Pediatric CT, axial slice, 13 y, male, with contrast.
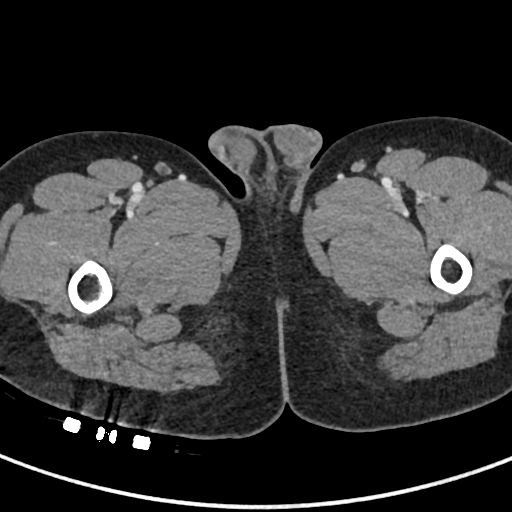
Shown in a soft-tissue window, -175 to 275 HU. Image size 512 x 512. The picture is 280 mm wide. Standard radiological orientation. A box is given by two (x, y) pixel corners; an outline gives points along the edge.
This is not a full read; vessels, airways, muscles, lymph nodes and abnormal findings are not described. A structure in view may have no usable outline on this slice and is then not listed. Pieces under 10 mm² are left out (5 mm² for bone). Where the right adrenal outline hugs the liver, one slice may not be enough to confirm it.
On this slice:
- Gonads (testes): outline (224, 129) (236, 132) (254, 143) (256, 147) (256, 155) (253, 164) (249, 168) (243, 168) (239, 165) (229, 151) (217, 141) (218, 134); (273, 126)-(313, 156)
- Bones: (68, 260)-(112, 313); (430, 244)-(472, 294)
- Skin surface: outline (420, 116) (468, 120) (511, 141) (511, 388) (506, 395) (459, 415) (395, 429) (341, 431) (288, 413) (247, 437) (209, 439) (186, 434) (151, 433) (97, 421) (67, 407) (54, 406) (28, 395) (1, 378) (1, 162) (37, 142) (61, 134) (86, 130) (135, 132) (167, 140) (188, 150) (241, 195) (244, 192) (242, 181) (208, 149) (212, 136) (222, 128) (250, 126) (257, 129) (277, 124) (298, 124) (331, 141) (373, 124)